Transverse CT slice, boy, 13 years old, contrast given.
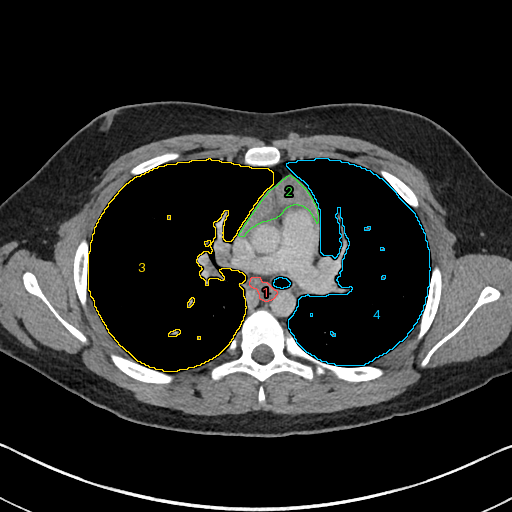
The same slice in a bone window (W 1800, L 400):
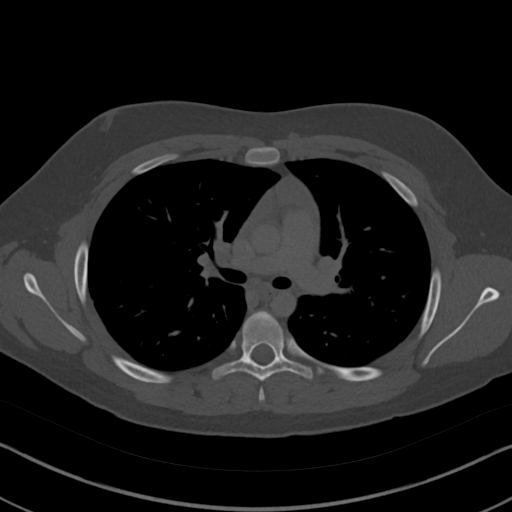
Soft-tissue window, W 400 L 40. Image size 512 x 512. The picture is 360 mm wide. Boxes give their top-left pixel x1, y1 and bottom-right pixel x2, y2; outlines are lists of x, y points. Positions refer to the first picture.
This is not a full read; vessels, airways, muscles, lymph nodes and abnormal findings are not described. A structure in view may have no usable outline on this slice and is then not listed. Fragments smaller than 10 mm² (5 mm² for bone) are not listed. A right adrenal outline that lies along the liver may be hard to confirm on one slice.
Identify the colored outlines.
1: esophagus
2: thymus
3: right lung
4: left lung
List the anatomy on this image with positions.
Spinal canal: outline [260, 345, 266, 345, 271, 350, 272, 358, 269, 361, 261, 362, 253, 358, 253, 350]
Right lung: outline [208, 158, 252, 168, 268, 168, 273, 172, 273, 184, 258, 199, 231, 241, 222, 237, 228, 214, 225, 210, 213, 223, 215, 237, 210, 245, 211, 253, 204, 251, 196, 260, 202, 268, 199, 274, 206, 285, 209, 278, 224, 278, 219, 271, 221, 268, 238, 270, 245, 275, 245, 280, 239, 284, 246, 306, 239, 328, 229, 344, 212, 359, 187, 369, 163, 371, 137, 361, 108, 332, 88, 290, 90, 242, 94, 227, 108, 203, 134, 177, 158, 166] with a hole [176, 329, 180, 331, 178, 334, 168, 335]
Left lung: x1=273 y1=277 x2=290 y2=288; outline [315, 158, 348, 162, 382, 178, 415, 213, 429, 249, 429, 286, 417, 322, 402, 341, 364, 365, 335, 365, 321, 361, 306, 352, 288, 328, 288, 319, 301, 296, 346, 294, 352, 288, 341, 287, 336, 280, 349, 244, 340, 208, 337, 208, 335, 216, 339, 223, 341, 246, 334, 258, 320, 252, 320, 210, 314, 196, 286, 166, 288, 162]
Heart: outline [293, 206, 300, 206, 309, 213, 317, 233, 317, 252, 311, 266, 318, 273, 307, 289, 301, 288, 289, 273, 261, 275, 232, 264, 236, 238, 245, 237, 254, 228, 277, 219]
Thymus: outline [288, 175, 294, 177, 307, 190, 313, 199, 317, 208, 318, 222, 316, 223, 306, 208, 294, 204, 287, 207, 276, 218, 263, 221, 252, 227, 244, 236, 239, 236, 238, 234, 244, 224, 267, 192]
Esophagus: outline [251, 277, 260, 277, 263, 282, 267, 282, 277, 291, 275, 297, 268, 301, 260, 299, 257, 290, 249, 285]
Bones: outline [27, 272, 35, 277, 41, 292, 55, 312, 64, 321, 80, 332, 85, 338, 84, 341, 76, 337, 58, 319, 48, 305, 39, 296, 29, 292, 26, 289, 23, 281, 23, 276]; outline [83, 242, 87, 246, 86, 287, 85, 300, 83, 303, 76, 290, 73, 275, 74, 258, 79, 246]; outline [113, 356, 122, 358, 163, 374, 169, 377, 170, 379, 164, 383, 145, 382, 136, 379, 122, 371, 114, 362, 112, 357]; outline [167, 154, 173, 154, 176, 156, 172, 159, 168, 159, 140, 173, 134, 173, 132, 171, 136, 166, 141, 163]; outline [259, 311, 265, 311, 274, 318, 283, 334, 283, 348, 281, 351, 283, 355, 289, 360, 308, 367, 311, 370, 312, 376, 310, 378, 287, 370, 277, 371, 263, 380, 246, 371, 233, 371, 217, 378, 212, 376, 216, 368, 238, 360, 242, 356, 242, 329, 244, 323, 252, 314] with a hole [260, 343, 266, 343, 274, 352, 274, 358, 265, 366, 257, 364, 250, 357, 252, 350]; outline [262, 147, 275, 148, 279, 155, 277, 161, 269, 164, 249, 163, 246, 160, 246, 155, 248, 151, 252, 148]; x1=258 y1=388 x2=264 y2=400; outline [289, 338, 292, 338, 296, 345, 308, 356, 315, 360, 319, 360, 321, 363, 325, 365, 340, 368, 371, 367, 379, 370, 381, 373, 377, 377, 362, 381, 350, 381, 344, 379, 338, 376, 332, 369, 317, 364, 311, 359, 302, 355, 292, 353, 288, 349, 286, 342]; outline [382, 172, 386, 172, 392, 175, 408, 187, 416, 197, 417, 204, 412, 205, 406, 201, 382, 174]; outline [435, 270, 439, 272, 441, 280, 440, 297, 433, 319, 429, 327, 421, 336, 420, 331, 422, 318, 428, 301, 432, 275]; outline [488, 286, 497, 290, 499, 292, 499, 296, 496, 299, 483, 303, 476, 308, 461, 328, 441, 344, 431, 354, 427, 362, 423, 364, 422, 363, 424, 359, 431, 349, 438, 342, 451, 333, 464, 320, 477, 303, 480, 294, 484, 288]
Skin surface: outline [170, 100, 247, 112, 283, 112, 327, 104, 375, 104, 414, 112, 446, 130, 485, 173, 511, 195, 511, 372, 439, 405, 367, 425, 306, 435, 246, 437, 189, 433, 129, 421, 1, 353, 0, 203, 99, 115, 121, 106]